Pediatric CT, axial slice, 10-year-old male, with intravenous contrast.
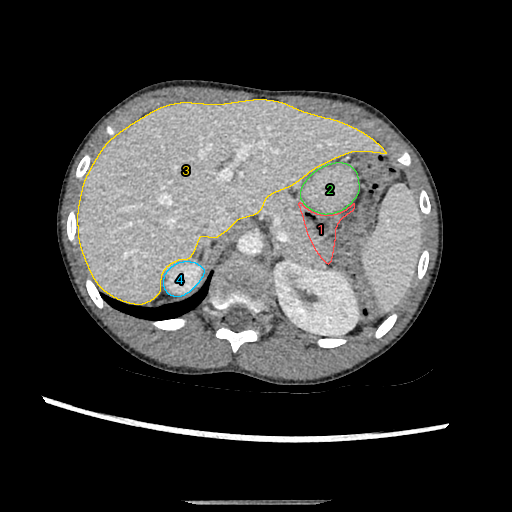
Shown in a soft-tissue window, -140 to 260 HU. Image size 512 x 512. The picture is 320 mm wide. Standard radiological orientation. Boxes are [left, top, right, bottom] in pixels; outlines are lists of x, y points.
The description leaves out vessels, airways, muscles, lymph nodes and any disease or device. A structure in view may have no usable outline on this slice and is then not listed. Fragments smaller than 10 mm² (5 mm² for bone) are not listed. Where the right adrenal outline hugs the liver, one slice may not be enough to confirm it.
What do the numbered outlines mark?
1: small intestine
2: stomach
3: liver
4: right kidney
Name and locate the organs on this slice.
- Spinal canal: outline 234,306 242,306 246,308 251,315 251,321 249,325 245,329 240,331 233,330 226,324 226,314 228,310
- Right lung: outline 206,283 208,285 207,292 194,307 180,315 168,317 166,319 147,319 144,317 137,317 135,315 131,315 125,311 121,311 113,307 108,302 108,299 111,299 116,300 122,304 126,304 128,306 140,306 142,308 159,308 166,304 175,304 177,302 183,302 191,298
- Liver: outline 253,99 282,102 347,124 372,138 386,153 352,151 336,157 292,185 269,195 257,213 238,219 217,237 201,236 189,258 179,259 166,267 161,275 160,291 150,301 129,303 104,291 93,278 82,253 77,213 86,175 105,144 130,124 169,104 223,104
- Spleen: outline 396,182 403,183 415,201 420,219 421,240 417,265 409,288 394,308 382,312 359,257 378,223 381,203 390,186
- Stomach: outline 335,162 346,163 356,171 359,190 352,202 342,210 327,214 319,213 303,203 300,198 300,190 303,183 314,171
- Pancreas: outline 279,193 288,193 294,198 299,209 305,234 313,250 325,265 324,269 293,262 282,252 279,242 285,242 287,236 278,226 283,220 280,216 268,217 264,212 266,201 273,195
- Small intestine: outline 299,202 312,212 321,215 332,215 339,213 354,203 353,210 344,216 337,224 335,229 335,240 332,257 328,264 317,253 307,234 303,217 298,205
- Large intestine: outline 359,153 385,154 395,162 400,171 400,176 381,194 376,207 374,226 357,255 358,264 379,312 379,318 366,326 360,323 360,304 351,283 332,264 338,226 356,209 362,193 362,175 352,162 352,158
- Right adrenal gland: outline 202,238 208,238 210,240 209,254 206,262 202,262 202,247 197,260 195,261 193,258 198,244
- Right kidney: outline 183,261 197,263 204,269 204,273 199,282 189,292 181,296 173,296 168,294 164,289 164,274 171,266
- Left kidney: outline 283,260 303,268 335,270 341,273 349,283 359,308 359,319 355,326 342,335 328,336 311,333 295,325 280,305 274,281 274,266
- Skeleton: [66, 212, 76, 240]; [76, 156, 90, 177]; [86, 280, 103, 308]; [107, 127, 113, 134]; outline 171,319 182,319 184,323 181,327 175,330 164,330 157,327 154,324 155,322; outline 233,295 243,297 244,299 248,300 258,311 255,311 250,307 248,303 243,301 235,300 222,309 216,307 213,303 213,300 216,300 220,304 222,304 229,298 232,298; outline 220,328 225,328 235,333 239,333 250,329 256,332 257,338 255,341 244,342 234,351 232,349 230,342 227,339 218,338 216,336 216,332; [318, 338, 345, 348]; [375, 314, 396, 338]; [398, 153, 410, 165]; [417, 251, 429, 278]; [419, 190, 430, 213]
- Outer skin contour: outline 172,80 207,80 264,90 314,90 350,96 379,111 415,148 431,175 439,199 443,225 441,259 423,307 408,329 388,349 341,378 313,386 280,386 232,372 184,375 144,363 116,342 87,311 70,281 58,243 58,201 66,171 84,138 104,115 137,91